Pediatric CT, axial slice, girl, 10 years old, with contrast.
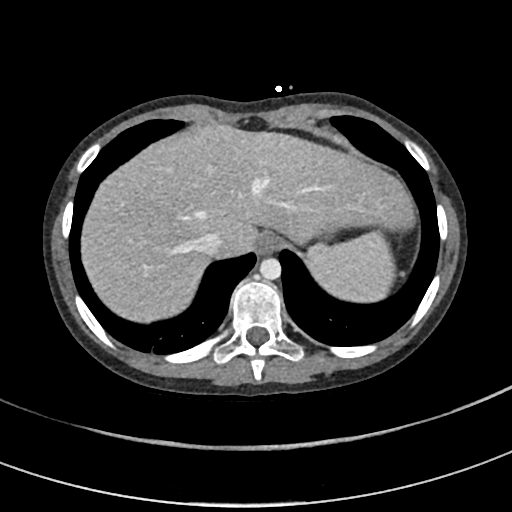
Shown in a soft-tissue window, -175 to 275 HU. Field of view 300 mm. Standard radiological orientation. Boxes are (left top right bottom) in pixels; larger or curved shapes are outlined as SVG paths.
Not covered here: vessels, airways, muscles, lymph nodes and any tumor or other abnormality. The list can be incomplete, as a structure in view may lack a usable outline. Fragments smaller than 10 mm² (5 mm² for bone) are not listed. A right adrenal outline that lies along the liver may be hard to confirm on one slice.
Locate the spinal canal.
At (247 327 267 345).
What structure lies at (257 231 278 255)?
Esophagus.
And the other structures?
- Right lung: outline M148 120H177L183 125L148 144L109 173L97 186L81 224V264L98 299L116 316L130 322L148 325L167 320L191 305L204 273L212 263L250 253L255 256L252 268L231 292L227 312L215 331L199 343L172 353L134 349L102 326L78 292L68 248L74 197L81 174L121 132Z
- Liver: outline M213 125L298 137L383 170L403 186L414 210L415 225L400 233L372 226L352 227L321 235L304 244L280 231L258 225L254 249L210 261L203 269L192 299L180 311L146 322L124 317L103 301L86 271L81 246L87 212L102 183L145 149L181 132Z
- Left lung: outline M335 116H352L376 124L425 171L435 202L439 235L433 276L413 312L386 337L358 345H331L319 341L292 318L284 300L281 252L288 250L294 254L317 287L334 300L347 304H379L395 296L410 279L422 244V218L402 174L359 149L332 123Z
- Spleen: outline M375 230L384 234L395 263V281L390 292L384 298L370 302L348 301L334 296L311 273L305 261L306 250L312 244H344Z
- Stomach: (319 233 338 242)
- Bones: (62 202 72 236); outline M77 297L83 302L100 325L111 345L101 340L84 321L76 305Z; (78 145 99 171); outline M215 338L219 339L211 346L205 355L198 359L188 362L175 363L169 361L166 358L170 355L183 352Z; outline M252 282L269 286L279 298L280 327L288 341L276 339L275 344L271 347L292 357L301 351L302 356L297 360L289 359L277 353L261 354L259 348L270 338V334L265 327L260 325L249 327L245 333L246 340L255 350L252 355L237 353L224 362L219 363L215 360V353L222 358L242 343L239 334L228 343L236 331L233 324V298L235 292L242 286Z; (252 359 263 379); (332 346 374 357); (406 143 428 169); outline M436 277L439 280V284L435 295L426 312L416 323L413 324L414 317L420 303L432 281Z; (437 206 447 238)
- Skin surface: outline M301 92H340L370 102L420 134L453 177L465 209L467 253L455 294L437 326L404 359L386 371L357 383L310 393L288 392L261 397L186 395L139 385L105 367L74 338L62 320L50 290L42 251L46 203L54 181L72 151L111 118L158 98L199 94L230 101H252Z